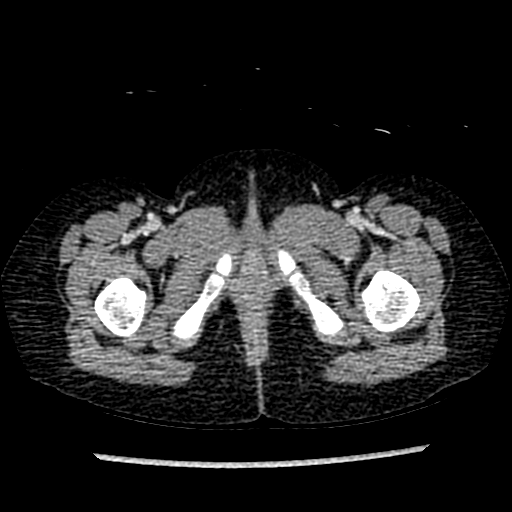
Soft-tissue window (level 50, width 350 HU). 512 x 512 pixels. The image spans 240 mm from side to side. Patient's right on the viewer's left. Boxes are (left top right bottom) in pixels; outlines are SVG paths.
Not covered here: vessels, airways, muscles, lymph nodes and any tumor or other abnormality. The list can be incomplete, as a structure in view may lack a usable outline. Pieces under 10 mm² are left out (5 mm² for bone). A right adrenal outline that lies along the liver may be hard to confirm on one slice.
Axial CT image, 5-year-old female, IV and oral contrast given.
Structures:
Upper right femur: (96 277 144 335); area 4.6 cm². Rectum at (239 292 263 334); area 1.8 cm². Upper left femur at outline M380 270H387L405 280L416 290L419 300L412 315L404 323L390 331H381L373 325L368 317L362 296L373 275Z; area 5.5 cm². The remaining bones are at outline M213 274L218 275L223 279V283L220 289L205 309L197 330L189 337H179L174 333V327L179 319L199 299L201 294L204 292L206 285L207 284V297L218 288L217 285H213L208 281L211 279L210 276Z; (216 255 231 275); (279 252 295 274); outline M296 272H298L301 275V277L298 280L301 284L299 288H305L306 282L308 284L307 287L309 289V293L315 299L324 303L338 317L342 325L337 331L333 333H324L318 330V326L313 318V314L309 307L308 301L291 284L292 283L290 281V277Z. Body surface (skin) at outline M251 148L292 152L313 162L343 184H354L381 173H409L431 179L458 196L482 226L510 275V300L492 351L480 371L407 409L370 419L322 425H295L271 420L234 425L156 421L92 405L38 381L22 358L1 301V265L37 214L56 196L84 182L129 177L156 190L166 191L203 161L225 152Z.